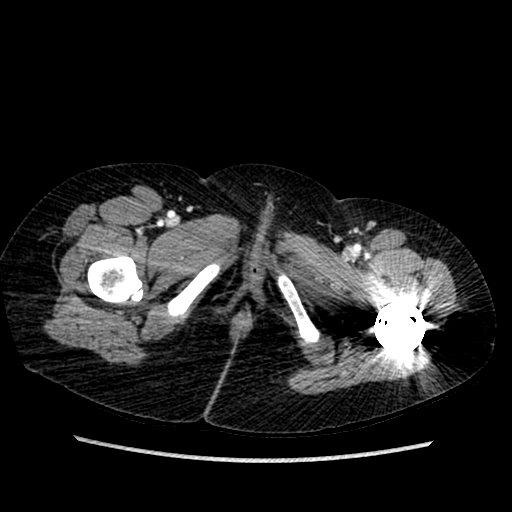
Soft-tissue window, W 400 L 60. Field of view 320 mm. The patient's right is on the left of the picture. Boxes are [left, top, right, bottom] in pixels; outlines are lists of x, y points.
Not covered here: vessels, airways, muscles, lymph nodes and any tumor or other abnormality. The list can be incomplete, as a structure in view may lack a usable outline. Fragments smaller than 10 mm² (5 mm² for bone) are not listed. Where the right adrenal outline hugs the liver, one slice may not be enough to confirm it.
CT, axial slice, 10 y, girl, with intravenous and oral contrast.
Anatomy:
- Right proximal femur: [87, 257, 142, 302]
- Other bones: outline 211,264 215,264 218,266 219,268 217,273 192,300 187,309 182,314 174,316 171,315 168,311 168,304 203,269; outline 282,275 285,276 292,284 306,315 318,332 318,337 316,341 307,342 300,335 294,313 278,284 278,279; [370, 299, 433, 356]
- Outer skin contour: outline 125,162 174,164 200,174 244,163 280,166 317,181 338,196 384,200 435,220 467,249 489,288 496,330 488,359 470,379 438,397 385,417 311,433 246,433 204,423 153,421 113,411 39,376 26,365 20,354 1,297 1,248 36,204 59,184 85,170